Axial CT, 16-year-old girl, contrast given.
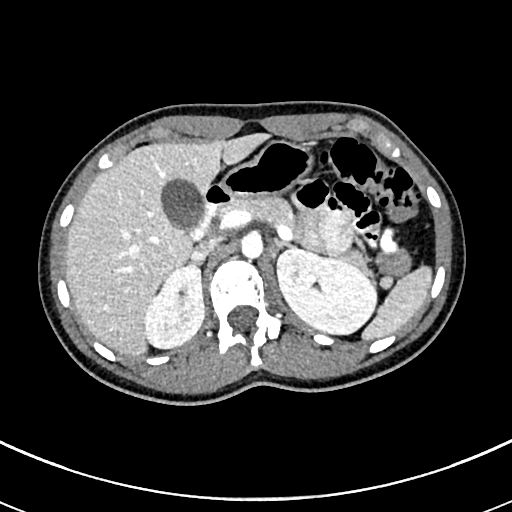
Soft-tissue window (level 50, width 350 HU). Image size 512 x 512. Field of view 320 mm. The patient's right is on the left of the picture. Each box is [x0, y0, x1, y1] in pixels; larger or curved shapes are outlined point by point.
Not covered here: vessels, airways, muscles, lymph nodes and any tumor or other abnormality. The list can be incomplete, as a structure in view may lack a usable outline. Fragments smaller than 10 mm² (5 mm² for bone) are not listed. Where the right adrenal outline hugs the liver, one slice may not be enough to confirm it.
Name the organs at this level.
Spinal canal, liver, gallbladder, spleen, stomach, pancreas, duodenum, small intestine, large intestine, right adrenal gland, left adrenal gland, right kidney and left kidney.
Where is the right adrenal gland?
At [194, 261, 203, 265].
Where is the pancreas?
Outline 272,196 283,198 289,205 294,216 293,231 285,223 280,223 276,228 264,220 255,220 251,212 243,209 231,209 223,217 218,219 218,215 222,209 225,206 232,204 237,197 263,198; outline 351,250 358,251 362,256 367,267 367,276 349,261 338,258 338,256.
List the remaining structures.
- Spinal canal: outline 240,305 251,306 258,311 255,323 247,331 240,331 234,328 228,322 229,313 235,307
- Liver: outline 254,133 267,133 269,136 241,160 223,166 202,193 186,177 174,177 161,187 162,211 174,228 187,235 191,249 187,261 167,276 144,309 142,330 147,351 141,355 128,355 100,341 78,312 67,272 68,233 92,182 142,146 201,144
- Gallbladder: outline 174,179 188,180 196,187 201,195 203,213 197,225 191,229 179,229 175,227 168,219 162,206 162,188 166,183
- Spleen: outline 423,265 429,265 432,268 433,277 429,291 417,311 395,332 376,339 364,340 361,336 362,332 373,320 379,306 392,289 390,287 388,289 382,288 379,284 380,277 389,275 393,278 393,283 395,284 406,274
- Stomach: outline 272,140 284,140 315,150 315,161 312,168 287,192 281,195 239,196 220,182 232,168 251,160 264,144
- Duodenum: outline 214,184 219,184 226,188 233,195 234,199 231,203 224,205 220,209 203,238 199,241 193,242 190,239 189,235 200,223 203,217 205,210 204,196 208,188
- Small intestine: outline 315,178 325,180 330,186 335,181 352,183 367,194 371,198 371,206 381,212 381,224 390,224 399,231 396,251 389,255 379,249 374,250 358,233 353,236 351,248 335,257 316,253 297,244 293,240 296,217 289,198 293,191
- Large intestine: outline 341,136 358,138 369,146 384,164 402,167 409,173 422,194 418,204 419,210 413,218 403,223 391,222 368,193 350,181 339,180 332,166 320,168 317,150 327,148; outline 401,246 406,250 410,257 411,263 408,271 396,280 390,274 380,274 377,271 375,265 376,253 381,252 387,256 393,256 396,254
- Left adrenal gland: [274, 237, 297, 250]
- Right kidney: outline 191,263 200,270 204,304 202,323 197,332 183,344 174,348 155,347 149,342 144,329 146,309 170,275
- Left kidney: outline 292,249 346,262 370,282 376,293 376,304 362,326 348,334 328,333 307,323 293,311 282,294 276,270 278,257
- Bones: [57, 280, 69, 306]; [60, 205, 73, 226]; [94, 343, 114, 360]; [99, 154, 112, 168]; [147, 356, 168, 365]; outline 234,260 246,262 257,271 263,283 265,310 279,321 279,331 276,337 270,338 268,332 265,331 265,341 257,347 257,354 261,360 261,363 257,365 251,362 251,349 254,345 253,337 259,327 256,324 259,310 252,305 237,304 226,317 232,329 231,334 233,336 239,334 245,343 236,342 223,353 219,348 219,318 213,306 210,285 214,274 221,266; [314, 334, 332, 344]; [370, 336, 394, 352]; [427, 187, 440, 207]; [431, 267, 444, 297]
- Skin surface: outline 292,100 345,102 379,112 420,150 446,182 463,225 465,269 457,301 442,329 420,353 398,368 368,381 330,391 303,392 260,386 212,403 172,405 123,393 94,378 69,355 57,338 44,311 38,285 38,252 44,221 66,177 112,131 150,110 176,104 256,104